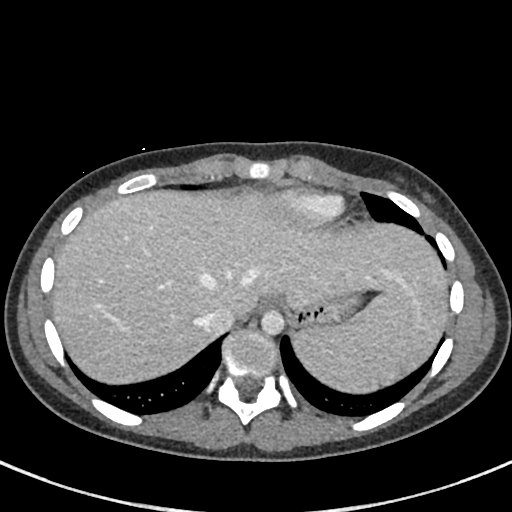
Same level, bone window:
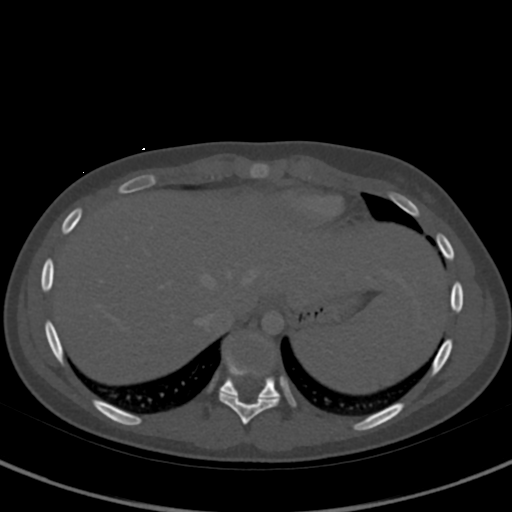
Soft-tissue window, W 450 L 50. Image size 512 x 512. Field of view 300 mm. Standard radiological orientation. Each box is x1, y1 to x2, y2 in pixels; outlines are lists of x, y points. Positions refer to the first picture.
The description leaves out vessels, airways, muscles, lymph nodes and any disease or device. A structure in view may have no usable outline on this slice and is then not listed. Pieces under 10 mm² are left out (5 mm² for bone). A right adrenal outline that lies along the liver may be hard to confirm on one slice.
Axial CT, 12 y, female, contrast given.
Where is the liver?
Outline [241, 185, 253, 189, 257, 205, 266, 214, 297, 230, 327, 231, 381, 222, 406, 228, 426, 240, 444, 269, 448, 292, 447, 319, 428, 358, 407, 372, 411, 360, 412, 325, 400, 302, 387, 290, 365, 290, 300, 307, 292, 307, 280, 294, 271, 293, 261, 295, 247, 316, 235, 321, 187, 361, 167, 373, 122, 384, 103, 383, 86, 374, 69, 355, 51, 315, 56, 257, 63, 241, 91, 210, 131, 194, 160, 189, 197, 192].
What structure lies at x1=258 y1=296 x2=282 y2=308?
Esophagus.
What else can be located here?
Spinal canal: x1=234 y1=377 x2=262 y2=395
Right lung: outline [217, 340, 220, 341, 220, 360, 208, 383, 189, 401, 165, 411, 155, 413, 128, 411, 95, 394, 76, 374, 77, 370, 88, 378, 109, 386, 138, 384, 174, 372]
Left lung: outline [284, 337, 288, 339, 293, 354, 309, 375, 322, 385, 343, 394, 354, 396, 372, 394, 403, 380, 426, 363, 429, 363, 429, 366, 423, 376, 405, 394, 381, 409, 362, 415, 333, 413, 312, 404, 288, 376, 280, 351]; outline [364, 193, 379, 196, 391, 201, 416, 221, 419, 225, 420, 231, 417, 231, 393, 221, 379, 221, 375, 219, 370, 213, 364, 201, 362, 196]
Heart: outline [284, 179, 308, 180, 355, 190, 363, 202, 366, 218, 358, 223, 325, 229, 290, 225, 266, 211, 256, 197, 256, 191, 263, 183]
Left breast: outline [391, 171, 397, 172, 405, 176, 422, 187, 438, 201, 439, 205, 436, 207, 431, 207, 426, 204, 405, 186, 393, 179, 389, 174]
Spleen: outline [385, 291, 399, 304, 410, 329, 407, 366, 401, 377, 370, 392, 351, 393, 326, 385, 308, 371, 294, 351, 291, 335, 302, 330, 341, 324]
Stomach: outline [355, 295, 363, 296, 365, 298, 363, 304, 352, 315, 339, 323, 317, 325, 299, 330, 295, 329, 292, 325, 292, 315, 299, 308, 317, 306, 333, 300]
Skeleton: x1=40 y1=258 x2=54 y2=291; outline [47, 320, 49, 320, 53, 324, 60, 339, 63, 351, 63, 364, 61, 364, 52, 353, 47, 341, 44, 329, 44, 325]; outline [76, 208, 81, 208, 81, 217, 73, 229, 70, 232, 64, 234, 61, 230, 62, 222, 67, 215]; outline [95, 399, 105, 402, 120, 410, 136, 416, 140, 418, 141, 421, 136, 425, 125, 425, 114, 421, 104, 415, 94, 406, 92, 401]; outline [150, 174, 155, 178, 155, 182, 153, 184, 129, 193, 120, 193, 118, 191, 118, 188, 125, 182, 138, 176]; outline [267, 377, 273, 378, 274, 388, 279, 394, 279, 401, 273, 407, 265, 409, 252, 417, 245, 424, 242, 422, 235, 411, 219, 399, 220, 387, 228, 378, 230, 378, 238, 393, 239, 400, 247, 404, 254, 403, 257, 400, 258, 394, 264, 387, 265, 379]; x1=226 y1=351 x2=249 y2=375; x1=250 y1=164 x2=268 y2=177; x1=280 y1=376 x2=295 y2=406; outline [396, 403, 402, 403, 404, 405, 401, 410, 391, 419, 369, 429, 354, 429, 354, 424, 361, 422, 372, 414, 379, 412]; outline [390, 192, 394, 192, 410, 200, 417, 207, 419, 215, 412, 215, 400, 207, 389, 197, 388, 194]; outline [447, 339, 450, 339, 452, 341, 452, 348, 450, 354, 441, 368, 435, 374, 431, 375, 432, 364, 434, 359, 440, 347]; x1=436 y1=233 x2=454 y2=260; x1=450 y1=281 x2=463 y2=312
Outer skin contour: outline [284, 141, 336, 144, 397, 158, 429, 177, 457, 206, 510, 293, 510, 349, 482, 391, 455, 414, 396, 443, 345, 456, 284, 463, 208, 461, 139, 449, 83, 430, 41, 403, 12, 362, 1, 331, 1, 304, 20, 251, 51, 204, 83, 176, 134, 154, 211, 142]